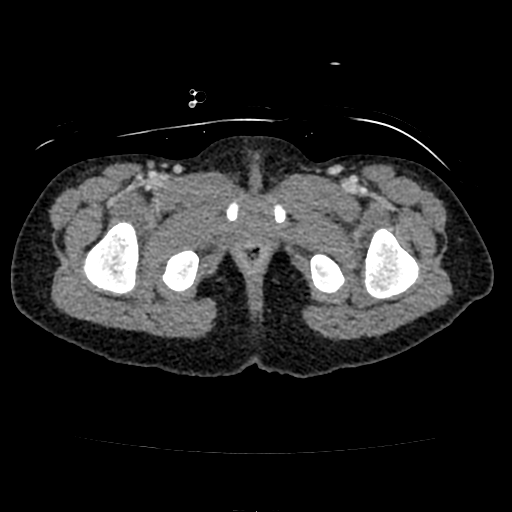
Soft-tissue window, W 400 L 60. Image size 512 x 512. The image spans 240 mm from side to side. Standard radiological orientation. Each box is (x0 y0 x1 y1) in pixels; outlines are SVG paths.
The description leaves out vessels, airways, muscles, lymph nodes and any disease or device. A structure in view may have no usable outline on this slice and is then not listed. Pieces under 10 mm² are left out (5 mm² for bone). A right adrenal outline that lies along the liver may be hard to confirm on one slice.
Axial CT, 3-year-old girl, contrast-enhanced.
Anatomy:
Right proximal femur at outline M121 223H127L133 228L137 244L134 282L128 290L123 292L96 284L88 276L85 269V261L90 251L114 226Z. Rectum: (235 239 268 273). Left proximal femur: outline M378 230H386L391 233L397 243L413 258L417 265L413 279L403 288L386 296H375L370 293L365 281L366 255L374 234Z. Other bones at (162 250 198 291); (227 203 237 220); (274 205 285 222); (310 254 344 292). Skin surface: outline M237 134L274 136L314 158L384 155L408 159L431 169L456 194L483 240L492 267L488 290L446 327L397 355L311 377L255 369L226 376L199 377L127 365L64 341L34 323L20 310L11 288L14 248L31 208L56 175L83 160L111 154L189 156L219 139Z.